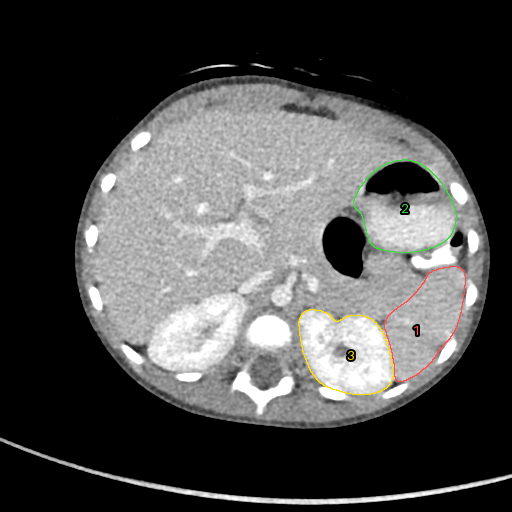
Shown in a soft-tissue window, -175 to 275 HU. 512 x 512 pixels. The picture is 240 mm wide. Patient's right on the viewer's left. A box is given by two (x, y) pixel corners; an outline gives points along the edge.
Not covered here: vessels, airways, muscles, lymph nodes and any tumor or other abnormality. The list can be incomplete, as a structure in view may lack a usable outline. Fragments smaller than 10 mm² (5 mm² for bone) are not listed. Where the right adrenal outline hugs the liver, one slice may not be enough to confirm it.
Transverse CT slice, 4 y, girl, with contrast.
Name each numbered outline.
1: spleen
2: stomach
3: left kidney
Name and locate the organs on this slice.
Liver: outline (220, 111) (268, 113) (318, 121) (386, 142) (411, 158) (392, 159) (374, 168) (342, 207) (318, 229) (291, 246) (280, 266) (259, 269) (235, 287) (210, 293) (172, 310) (152, 327) (145, 343) (131, 344) (119, 335) (110, 321) (97, 282) (96, 245) (107, 200) (129, 163) (155, 137) (180, 122); area 88.9 cm²
Right kidney: outline (223, 292) (237, 292) (246, 301) (245, 314) (230, 351) (217, 363) (194, 371) (171, 371) (156, 365) (148, 354) (147, 343) (157, 324) (184, 306); area 12.3 cm²
Vertebral canal: outline (261, 356) (266, 356) (274, 359) (277, 362) (280, 370) (279, 379) (273, 385) (268, 387) (256, 385) (251, 380) (249, 374) (249, 369) (252, 362) (256, 358)
Pancreas: outline (311, 235) (317, 239) (319, 253) (324, 262) (335, 274) (343, 278) (364, 280) (379, 276) (399, 264) (421, 274) (423, 278) (406, 299) (381, 318) (360, 312) (332, 313) (317, 300) (319, 279) (302, 267) (305, 260) (292, 251) (298, 241); area 10.1 cm²
Left kidney: outline (309, 309) (326, 312) (336, 321) (349, 315) (363, 315) (376, 322) (391, 357) (393, 376) (389, 385) (375, 393) (352, 394) (320, 383) (308, 367) (299, 335) (299, 318); area 13.9 cm²
Small bowel: outline (341, 214) (353, 218) (360, 224) (365, 239) (372, 248) (380, 252) (399, 254) (405, 258) (405, 262) (397, 263) (375, 275) (360, 278) (345, 277) (334, 271) (322, 254) (321, 233) (330, 219); area 6.9 cm²
Stomach: outline (402, 159) (428, 168) (446, 189) (456, 213) (453, 231) (444, 242) (414, 252) (374, 247) (368, 240) (362, 216) (353, 205) (359, 187) (373, 171) (388, 162); area 16.1 cm²
Spleen: outline (449, 266) (460, 267) (465, 275) (457, 326) (425, 368) (406, 380) (397, 381) (384, 322) (394, 309) (417, 290) (429, 272); area 12.7 cm²
Large bowel: outline (458, 228) (460, 228) (463, 231) (463, 245) (456, 263) (434, 267) (424, 272) (421, 272) (412, 266) (410, 258) (413, 254) (442, 246) (452, 237) (456, 229); area 2.6 cm²
Bone: (85, 225)-(98, 251); (88, 286)-(102, 310); (101, 173)-(116, 193); (121, 345)-(143, 364); (131, 132)-(150, 151); (176, 372)-(201, 381); outline (244, 369) (249, 376) (250, 383) (259, 390) (265, 391) (275, 387) (280, 380) (285, 376) (290, 376) (292, 379) (293, 383) (291, 389) (289, 392) (285, 394) (277, 395) (270, 399) (263, 407) (261, 413) (258, 413) (257, 404) (245, 392) (240, 391) (238, 389) (232, 389) (234, 380) (237, 375); outline (264, 316) (279, 318) (288, 325) (291, 333) (289, 342) (270, 349) (252, 344) (248, 340) (246, 336) (248, 328) (258, 318); (319, 386)-(347, 400); (382, 383)-(407, 398); (437, 337)-(456, 363); (450, 182)-(468, 204); (465, 280)-(477, 308); (467, 229)-(478, 253)
Body surface (skin): outline (233, 73) (280, 76) (390, 106) (422, 124) (445, 144) (473, 191) (489, 246) (487, 289) (479, 321) (453, 367) (426, 391) (388, 413) (351, 425) (317, 429) (277, 428) (196, 415) (161, 399) (128, 375) (102, 344) (86, 315) (75, 272) (75, 237) (84, 199) (100, 166) (130, 129) (168, 95) (191, 82)